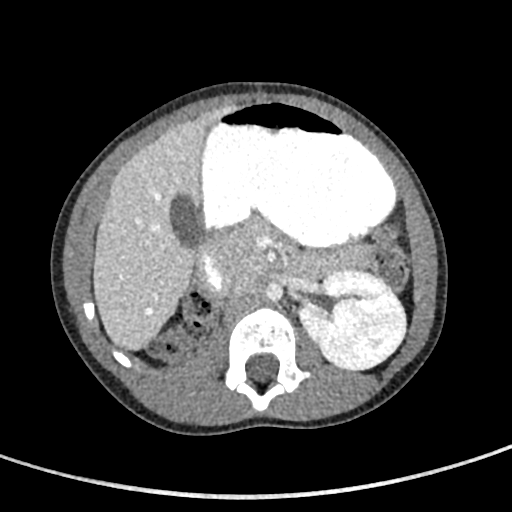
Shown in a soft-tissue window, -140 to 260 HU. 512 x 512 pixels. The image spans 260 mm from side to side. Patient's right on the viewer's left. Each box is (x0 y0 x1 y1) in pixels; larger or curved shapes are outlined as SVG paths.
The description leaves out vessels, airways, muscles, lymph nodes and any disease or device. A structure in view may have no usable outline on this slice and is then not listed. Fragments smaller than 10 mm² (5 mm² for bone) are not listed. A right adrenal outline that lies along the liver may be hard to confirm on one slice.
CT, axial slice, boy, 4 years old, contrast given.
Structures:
[{"structure": "liver", "location": ["outline M232 104L209 127L202 145L201 198L186 188H180L171 194L166 204V222L173 240L194 256L189 284L145 345L136 350L122 349L106 330L94 290L98 232L112 183L133 156L164 133L186 120Z"], "area": "42.9 cm²"},
{"structure": "large intestine", "location": ["outline M194 277L219 306L217 331L202 354L181 365L175 366L154 359L146 353L145 349L185 295Z", "(368 220 412 295)"], "area": "15.0 cm²"},
{"structure": "gallbladder", "location": ["(167 190 209 251)"], "area": "4.8 cm²"},
{"structure": "duodenum", "location": ["(195 237 229 301)"], "area": "3.9 cm²"},
{"structure": "stomach", "location": ["outline M262 101H283L313 110L340 124L365 143L386 167L396 187L397 199L385 219L362 237L317 248L297 242L258 211L235 227L208 230L201 167L206 137L213 124L226 112Z"], "area": "55.4 cm²"},
{"structure": "pancreas", "location": ["outline M255 213H259L304 248L324 249L362 243L371 247L373 257L362 269L337 267L319 280L311 279L288 272L286 249L281 241L258 235L254 239V246L267 259L265 271L259 276L241 277L229 283L223 268L226 234Z"], "area": "12.4 cm²"},
{"structure": "spinal canal", "location": ["(245 353 279 382)"]},
{"structure": "left kidney", "location": ["outline M338 269L360 270L379 278L395 295L405 314V332L398 346L386 358L368 368L347 369L331 362L299 316L304 307L325 312L333 310L338 298L328 295L324 279Z"], "area": "18.9 cm²"},
{"structure": "bones", "location": ["(83 303 93 319)", "(113 351 130 366)", "outline M262 308L276 311L289 322L295 338V365L309 375L292 391L285 390L274 396L266 408L258 410L244 393L232 390L226 385V374L230 367L229 345L232 331L245 316Z with a hole M262 351L277 356L280 363L277 376L279 383L263 396H259L244 382L246 378L244 364L251 354Z"]},
{"structure": "skin surface", "location": ["outline M226 82L296 84L318 90L351 106L380 128L399 148L417 174L439 222L447 259V298L439 337L427 359L398 392L375 409L344 423L315 429L254 427L217 435H184L166 431L132 413L104 388L75 350L58 316L50 275L52 239L64 201L79 176L113 138L142 116L183 94Z"]}]